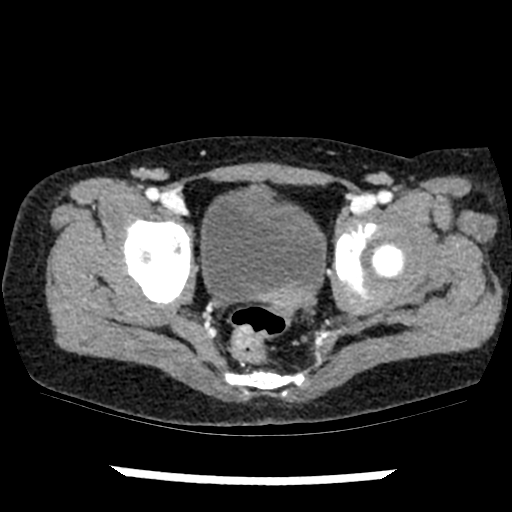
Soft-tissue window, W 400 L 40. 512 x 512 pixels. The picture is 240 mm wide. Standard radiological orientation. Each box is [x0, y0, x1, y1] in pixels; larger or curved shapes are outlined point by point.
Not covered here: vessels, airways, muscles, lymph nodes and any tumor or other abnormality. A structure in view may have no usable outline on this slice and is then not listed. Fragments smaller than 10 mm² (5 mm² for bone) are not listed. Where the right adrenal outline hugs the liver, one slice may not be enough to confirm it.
Axial CT, 7-year-old female, with intravenous contrast.
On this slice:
- Bladder: outline 216,198 254,216 287,205 303,209 325,239 320,287 291,289 248,300 227,300 212,293 202,272 201,235 206,211
- Large bowel: [221, 184, 287, 213]; outline 247,305 276,305 291,313 291,329 268,343 269,358 262,365 237,361 230,354 231,329 225,315 234,308
- Uterus with cervix: [265, 290, 308, 307]
- Head of the left femur: [373, 244, 403, 276]
- Remaining bones: outline 138,220 175,223 185,231 189,239 187,278 179,294 166,303 150,299 128,272 124,244 128,229; [226, 372, 302, 389]; outline 368,224 372,224 375,229 366,239 359,255 359,263 362,271 362,287 364,290 364,292 361,294 338,276 336,271 336,247 338,240 342,235 351,233
- Body surface (skin): outline 217,136 315,137 400,155 459,147 483,151 494,166 510,210 511,271 510,302 491,353 478,377 456,391 376,413 323,423 271,427 202,427 151,421 69,397 37,381 24,362 1,301 1,263 24,197 40,180 70,166 162,144